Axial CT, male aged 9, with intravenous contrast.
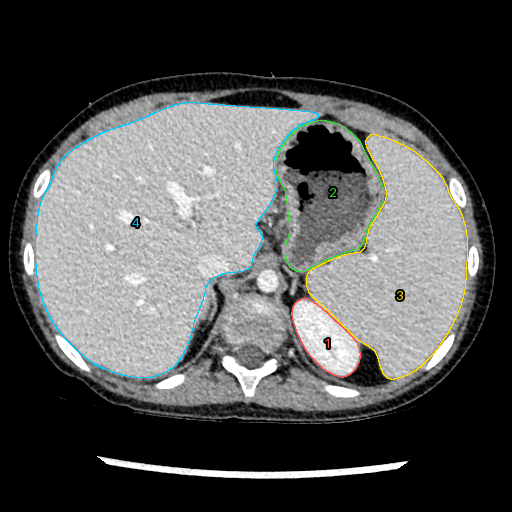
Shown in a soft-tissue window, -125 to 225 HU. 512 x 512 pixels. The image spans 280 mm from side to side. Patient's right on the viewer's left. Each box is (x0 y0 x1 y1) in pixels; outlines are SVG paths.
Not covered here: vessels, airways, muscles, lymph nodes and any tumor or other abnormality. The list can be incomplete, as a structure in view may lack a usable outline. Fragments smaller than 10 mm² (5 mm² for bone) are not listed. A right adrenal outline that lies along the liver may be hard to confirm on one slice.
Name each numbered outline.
1: left kidney
2: stomach
3: spleen
4: liver
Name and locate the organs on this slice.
[{"structure": "spinal canal", "location": ["(235 343 264 367)"]},
{"structure": "liver", "location": ["outline M184 102L311 111L319 116L295 128L275 154L273 168L277 189L255 225L262 239L251 266L243 271L218 275L207 284L187 346L172 368L152 377H131L89 361L63 337L50 319L36 275L38 209L56 166L73 148L106 130Z"]},
{"structure": "spleen", "location": ["outline M370 134L407 146L440 174L462 214L467 235L465 289L453 324L434 353L420 367L394 379L382 373L375 352L355 338L314 299L306 286V275L312 268L338 256L359 252L364 247L368 229L385 200L382 177L365 144Z"]},
{"structure": "stomach", "location": ["outline M317 120L337 123L360 141L382 184L383 201L360 247L305 271H296L286 261L288 212L275 160L292 132Z"]},
{"structure": "right adrenal gland", "location": ["(200 284 216 321)"]},
{"structure": "left adrenal gland", "location": ["(289 273 305 294)"]},
{"structure": "left kidney", "location": ["outline M304 297L326 311L357 342L360 358L356 368L350 374L340 377L326 371L304 348L291 315L294 303Z"]},
{"structure": "bones", "location": ["(24 244 34 274)", "(34 171 49 197)", "outline M57 336L62 337L80 355L88 367V370L78 366L65 354L57 342Z", "(157 374 184 389)", "outline M225 356L233 358L238 365L248 370L258 369L262 367L266 362L272 359L276 361V367L272 372L261 377L255 386L253 394L247 396L236 375L224 367L222 362Z", "(326 385 357 397)", "outline M451 335H453V341L449 349L437 363L427 369L426 367L428 362L435 352L443 342Z", "(450 179 466 206)", "(467 247 478 275)"]},
{"structure": "skin surface", "location": ["outline M198 72L318 78L382 92L420 112L463 161L477 184L491 223L495 249L493 288L485 317L470 347L454 368L425 395L380 416L335 423L182 419L139 413L110 403L61 371L45 354L18 306L8 263L12 212L24 175L50 139L96 99L136 82Z"]}]